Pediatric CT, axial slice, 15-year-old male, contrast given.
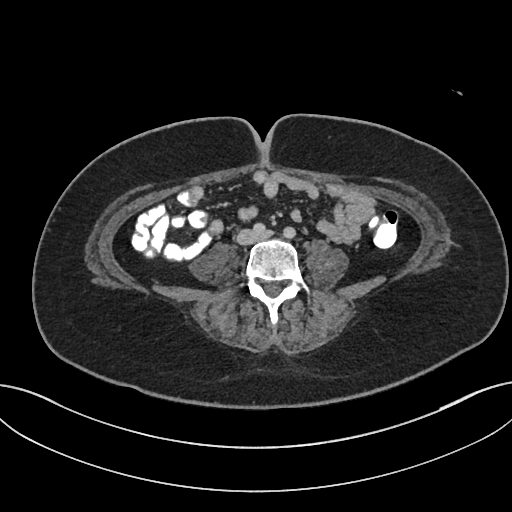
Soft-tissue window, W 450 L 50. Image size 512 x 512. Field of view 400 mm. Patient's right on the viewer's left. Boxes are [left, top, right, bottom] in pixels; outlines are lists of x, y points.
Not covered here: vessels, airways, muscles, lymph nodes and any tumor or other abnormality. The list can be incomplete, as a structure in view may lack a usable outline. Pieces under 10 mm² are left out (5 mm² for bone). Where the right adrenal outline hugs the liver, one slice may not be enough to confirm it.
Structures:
[{"structure": "small intestine", "location": ["outline 162,203 165,204 171,217 188,215 197,209 204,210 207,212 210,222 217,218 223,222 223,232 215,236 197,255 187,261 171,261 159,255 152,258 145,257 132,246 132,233 140,214 with a hole 186,219 192,227 204,230 198,238 192,244 184,247 172,242 165,243 167,227 169,225 181,227", "[176, 186, 203, 207]", "[237, 204, 258, 219]", "outline 258,170 263,170 268,174 272,174 275,171 277,171 298,179 305,180 316,187 318,196 312,198 305,190 291,189 284,183 280,182 277,185 276,195 272,198 269,198 264,193 263,183 258,183 253,179 254,173", "[289, 209, 301, 222]", "outline 325,183 343,184 373,198 378,203 374,207 374,215 360,226 360,239 353,241 349,245 343,242 336,243 332,241 315,226 320,219 332,223 335,221 333,208 339,197 330,196 326,191"]},
{"structure": "large intestine", "location": ["[368, 209, 398, 248]"]},
{"structure": "bones", "location": ["outline 271,240 285,242 293,247 297,254 297,266 302,281 307,288 300,282 296,282 299,289 292,298 285,299 279,304 275,323 270,319 270,312 266,304 250,293 248,286 249,277 246,273 252,248 260,242 with a hole 256,276 267,280 290,278 293,281 277,297 270,298 253,281 253,278"]},
{"structure": "skin surface", "location": ["outline 291,114 322,114 380,124 437,148 466,172 491,207 509,257 509,293 493,330 469,351 396,387 349,401 294,409 221,409 168,401 108,383 59,359 44,341 36,322 32,274 38,244 50,213 77,174 111,147 167,124 231,116 244,120 263,134 278,120"]}]